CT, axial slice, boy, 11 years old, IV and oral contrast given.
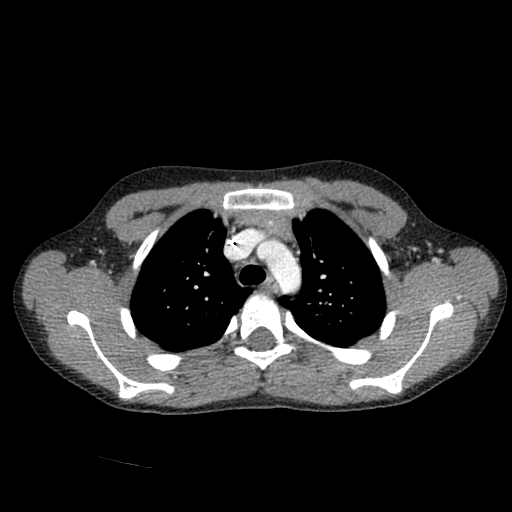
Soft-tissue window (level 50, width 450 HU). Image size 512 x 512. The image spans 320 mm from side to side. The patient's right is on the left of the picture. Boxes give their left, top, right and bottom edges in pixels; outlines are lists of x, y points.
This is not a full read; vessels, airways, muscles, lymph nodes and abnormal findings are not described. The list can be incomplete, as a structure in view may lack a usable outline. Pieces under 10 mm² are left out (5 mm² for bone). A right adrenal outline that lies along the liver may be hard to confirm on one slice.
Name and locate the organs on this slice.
- Spinal canal: left=250, top=329, right=273, bottom=350
- Right lung: outline (198, 210) (207, 211) (215, 221) (219, 221) (225, 231) (221, 253) (231, 268) (232, 279) (240, 288) (250, 291) (214, 341) (186, 349) (167, 349) (138, 328) (132, 316) (132, 295) (142, 266) (154, 247) (177, 222)
- Left lung: outline (314, 210) (328, 212) (341, 221) (366, 248) (379, 272) (383, 316) (370, 333) (344, 345) (311, 335) (297, 323) (293, 311) (282, 302) (285, 299) (290, 304) (297, 304) (300, 300) (302, 251) (293, 225) (295, 222) (301, 224) with a hole (312, 248) (324, 261) (322, 264) (311, 256) with a hole (326, 299) (332, 303) (330, 306) (317, 303)
- Thymus: outline (245, 210) (260, 210) (272, 212) (285, 217) (290, 225) (291, 237) (289, 239) (285, 239) (262, 227) (258, 227) (252, 224) (237, 224) (235, 221) (235, 215) (238, 212)
- Esophagus: left=265, top=276, right=277, bottom=292
- Bones: outline (72, 310) (80, 312) (87, 317) (89, 320) (93, 339) (100, 351) (104, 357) (122, 375) (128, 379) (140, 383) (166, 383) (173, 387) (173, 391) (171, 393) (168, 393) (162, 389) (150, 389) (140, 391) (129, 398) (121, 397) (119, 394) (120, 385) (117, 378) (97, 354) (86, 330) (78, 324) (71, 325) (68, 322) (67, 315); outline (122, 308) (125, 308) (129, 312) (134, 327) (135, 335) (133, 337) (131, 337) (127, 333) (122, 325) (120, 313); outline (155, 230) (157, 230) (157, 233) (151, 247) (141, 262) (135, 268) (134, 258) (137, 251) (144, 240); left=148, top=354, right=180, bottom=370; left=223, top=188, right=294, bottom=210; left=226, top=316, right=237, bottom=333; outline (256, 295) (265, 296) (276, 306) (280, 316) (283, 343) (292, 347) (288, 353) (278, 356) (264, 368) (261, 368) (245, 357) (238, 355) (234, 351) (237, 347) (243, 347) (249, 351) (264, 352) (272, 350) (278, 345) (278, 341) (272, 332) (262, 325) (259, 325) (245, 338) (242, 338) (240, 331) (242, 312) (245, 304); outline (287, 312) (290, 313) (293, 321) (297, 326) (312, 339) (332, 348) (366, 350) (370, 353) (370, 356) (365, 362) (361, 364) (350, 364) (340, 361) (330, 349) (319, 346) (289, 329) (285, 324) (285, 315); outline (446, 302) (452, 305) (452, 314) (447, 318) (438, 320) (434, 324) (425, 347) (405, 372) (401, 381) (401, 389) (398, 392) (392, 393) (377, 385) (362, 385) (354, 389) (350, 386) (350, 382) (352, 380) (360, 378) (383, 377) (392, 374) (402, 368) (413, 357) (424, 341) (428, 333) (431, 311) (435, 306); outline (371, 238) (374, 240) (385, 256) (388, 271) (387, 274) (381, 269) (372, 253) (369, 246) (369, 240); left=380, top=311, right=395, bottom=339
- Skin surface: outline (320, 160) (355, 162) (384, 174) (400, 186) (428, 218) (478, 242) (501, 266) (509, 292) (499, 321) (482, 351) (457, 374) (411, 401) (387, 407) (330, 412) (277, 407) (165, 415) (127, 411) (104, 403) (55, 372) (29, 344) (16, 316) (13, 300) (14, 285) (22, 265) (45, 241) (80, 222) (125, 176) (145, 168) (166, 165) (258, 170)